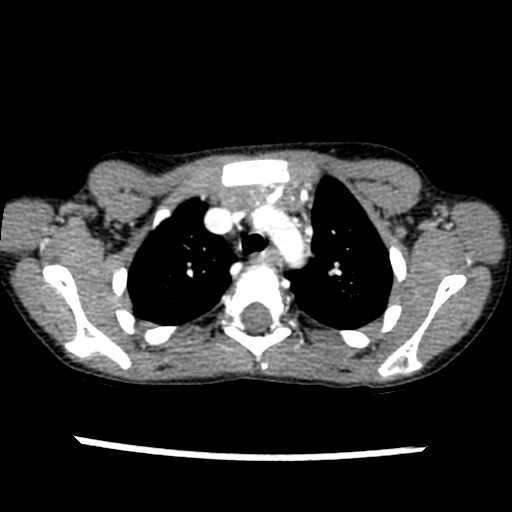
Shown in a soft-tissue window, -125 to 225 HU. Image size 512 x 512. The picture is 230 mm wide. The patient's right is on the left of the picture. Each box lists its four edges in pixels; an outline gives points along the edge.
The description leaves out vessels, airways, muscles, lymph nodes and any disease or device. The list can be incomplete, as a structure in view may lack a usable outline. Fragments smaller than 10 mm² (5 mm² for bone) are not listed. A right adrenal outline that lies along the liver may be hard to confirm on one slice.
Axial CT image, 6-year-old male, IV and oral contrast given.
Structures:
| Label | Position |
|---|---|
| Vertebral canal | left=243, top=304, right=270, bottom=332 |
| Right lung | outline (192, 198) (206, 205) (202, 217) (204, 227) (221, 236) (236, 257) (228, 269) (229, 284) (211, 308) (190, 320) (161, 324) (142, 319) (134, 313) (128, 290) (132, 262) (148, 236) (181, 204); area 18.4 cm² |
| Left lung | outline (326, 177) (339, 181) (360, 205) (386, 249) (392, 273) (383, 311) (371, 321) (351, 329) (333, 327) (308, 315) (296, 302) (286, 275) (302, 269) (314, 255) (311, 211) (318, 187); area 20.6 cm² |
| Esophagus | left=261, top=248, right=283, bottom=264 |
| Bone | outline (50, 265) (60, 265) (70, 273) (86, 319) (121, 349) (129, 359) (130, 364) (128, 367) (122, 367) (112, 358) (99, 351) (94, 351) (81, 357) (68, 350) (65, 345) (71, 342) (76, 336) (76, 318) (62, 294) (44, 278) (43, 270) (46, 266); left=112, top=268, right=126, bottom=295; left=116, top=310, right=133, bottom=333; left=145, top=326, right=174, bottom=344; left=154, top=209, right=169, bottom=225; left=222, top=159, right=289, bottom=186; outline (226, 327) (233, 328) (251, 337) (264, 337) (272, 334) (275, 330) (282, 327) (287, 328) (290, 332) (288, 335) (278, 342) (268, 346) (258, 356) (240, 342) (228, 335) (224, 330); left=232, top=264, right=283, bottom=314; left=341, top=330, right=368, bottom=347; outline (454, 274) (464, 276) (466, 279) (465, 283) (439, 306) (423, 331) (417, 343) (415, 353) (416, 360) (421, 365) (411, 371) (398, 371) (386, 376) (382, 375) (379, 372) (381, 366) (394, 352) (413, 336) (425, 321) (433, 305) (438, 287) (442, 280) (446, 276); left=382, top=305, right=400, bottom=332; left=390, top=247, right=405, bottom=280 |
| Body surface (skin) | outline (300, 141) (369, 142) (395, 149) (410, 158) (438, 186) (484, 200) (510, 222) (510, 282) (478, 335) (439, 371) (410, 383) (384, 388) (340, 389) (259, 381) (199, 386) (136, 385) (111, 381) (82, 373) (60, 361) (31, 331) (1, 290) (1, 210) (20, 196) (67, 193) (80, 183) (99, 158) (118, 151) (185, 152) |